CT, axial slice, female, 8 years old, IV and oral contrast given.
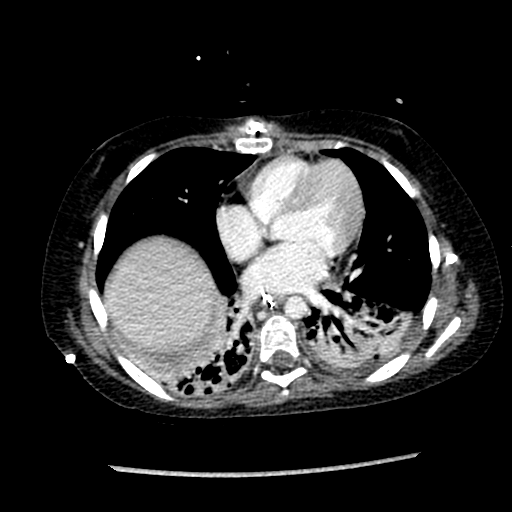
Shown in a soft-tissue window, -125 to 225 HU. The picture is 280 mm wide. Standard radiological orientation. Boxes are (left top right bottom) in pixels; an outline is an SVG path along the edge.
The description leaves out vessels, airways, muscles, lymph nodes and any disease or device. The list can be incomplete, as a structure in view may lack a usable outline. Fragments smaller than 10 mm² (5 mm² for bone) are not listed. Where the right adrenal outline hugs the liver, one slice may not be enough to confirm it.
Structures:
| Label | Position |
|---|---|
| Spinal canal | outline M278 350H284L290 354L293 359V363L291 366L287 368H275L270 365V356Z |
| Right lung | outline M179 148H207L253 157L237 174L217 181L224 187L215 207V230L233 273L235 289L231 293L221 289L198 246L164 231L146 233L128 243L117 254L99 284L96 279L98 260L114 205L143 170L161 156Z with a hole M192 193L186 204L176 198L177 195L186 197Z; 31.2 cm² |
| Left lung | outline M342 148L355 150L382 166L421 216L427 235L431 280L425 301L418 309H404L387 301L366 297L360 298L358 306L354 304L356 294L346 285L364 270L363 265L355 262L366 205L352 169L339 156L329 153Z; (380 309 390 319); 26.6 cm² |
| Heart | outline M303 151L334 157L354 175L364 204L359 237L342 271L328 286L291 295L264 290L248 296L240 287L219 236L216 222L218 204L228 185L258 160L275 154Z; 51.1 cm² |
| Esophagus | outline M263 293H271L278 296L281 299L280 308L276 311H266L261 308L259 304V299Z; 1.1 cm² |
| Right breast | outline M128 130H134L144 137L141 152L103 190L97 193H89L79 189L74 183V178L82 165L103 143L117 134Z; 7.2 cm² |
| Left breast | outline M353 111L384 116L406 125L431 147L435 155L433 163L423 172H414L381 146L351 134L345 128L344 119L349 112Z; 8.5 cm² |
| Liver | outline M155 240L176 244L197 259L207 275L215 304L213 317L204 333L187 348L164 356L146 353L121 335L110 314L107 297L112 277L126 255L139 244Z; 28.6 cm² |
| Bones | outline M90 291H94L97 294L106 311V319L102 327L92 310L89 296Z; (94 216 106 253); outline M120 358L129 360L137 368L150 377L159 386L167 397L162 398L153 394L138 383L125 370L119 360Z; outline M151 154L154 155L149 162L135 176L127 180L130 170L140 160Z; outline M250 137L256 139L268 138L271 141V146L264 152L255 153L243 152L236 147V141L238 139Z; outline M273 316L285 320L294 326L293 330L295 333V346L298 352L295 357L288 351L279 348L276 349L265 361L261 360L260 353L262 343L259 336L262 328Z; outline M301 367L305 371L301 375L294 378L285 386H282L272 381H268L264 379L261 375L264 371H268L272 375L282 376Z; outline M401 355H406L407 360L395 373L379 381L369 380V378L382 366Z; outline M384 162L396 168L406 178L410 186L416 191L414 195H410L402 187L385 166Z; (423 298 437 328); outline M456 317L460 319L459 326L428 357L426 353L435 344L452 320Z; (429 237 440 267) |
| Skin surface | outline M315 109L358 110L398 120L418 133L459 181L489 233L503 288L499 327L483 356L456 377L408 397L368 407L300 415L236 419L163 417L122 407L100 394L54 345L46 332L41 309L42 268L49 234L62 198L85 160L112 136L161 117H233Z |